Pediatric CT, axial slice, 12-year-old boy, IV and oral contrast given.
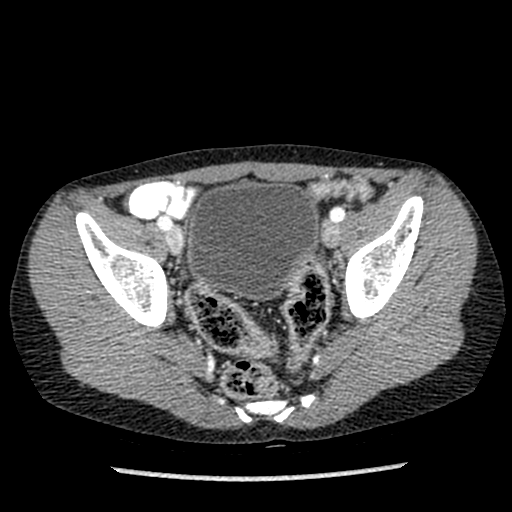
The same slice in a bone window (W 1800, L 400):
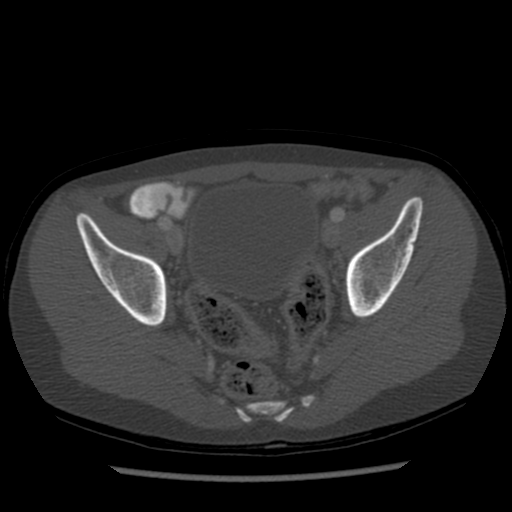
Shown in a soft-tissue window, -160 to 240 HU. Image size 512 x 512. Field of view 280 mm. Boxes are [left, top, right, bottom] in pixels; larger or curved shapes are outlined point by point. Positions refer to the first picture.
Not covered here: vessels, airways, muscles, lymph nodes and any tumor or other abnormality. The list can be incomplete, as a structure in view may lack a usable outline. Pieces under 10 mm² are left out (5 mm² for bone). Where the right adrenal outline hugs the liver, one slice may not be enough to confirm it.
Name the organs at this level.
Small intestine, large intestine, urinary bladder and rectum.
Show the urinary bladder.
Outline 239,184 295,186 302,189 315,205 317,235 313,250 295,270 287,285 268,299 246,297 207,285 194,276 188,265 190,221 197,202 208,192.
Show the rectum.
At [220, 359, 279, 400].
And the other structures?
- Small intestine: [124, 181, 199, 219]
- Large intestine: outline 192,284 203,285 218,292 270,331 279,344 280,359 265,361 242,353 225,353 214,348 197,329 188,313 186,290; outline 313,258 324,269 327,276 329,312 325,325 299,367 289,369 286,366 286,358 291,338 283,305 294,277; [308, 176, 374, 202]
- Skeleton: outline 80,212 88,214 116,245 147,255 158,263 165,276 167,289 166,314 160,324 148,326 138,322 105,288 88,258 78,232 76,216; [236, 408, 251, 422]; [246, 401, 285, 413]; [274, 407, 293, 422]; [301, 395, 314, 407]; outline 414,196 421,198 423,209 407,269 395,291 379,310 364,318 358,317 352,313 347,300 345,274 348,262 360,248 383,235 393,225 406,200
- Outer skin contour: outline 256,144 306,144 414,160 440,170 459,187 487,231 505,293 499,332 474,387 462,398 440,409 369,431 317,442 243,446 183,443 131,433 78,417 49,402 37,388 22,359 9,315 10,289 19,251 42,204 65,184 97,172 188,150